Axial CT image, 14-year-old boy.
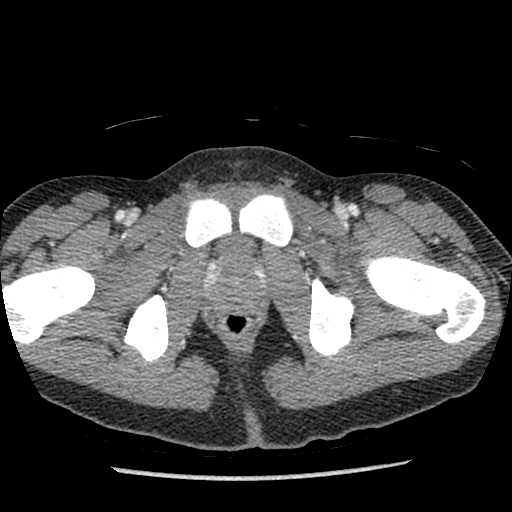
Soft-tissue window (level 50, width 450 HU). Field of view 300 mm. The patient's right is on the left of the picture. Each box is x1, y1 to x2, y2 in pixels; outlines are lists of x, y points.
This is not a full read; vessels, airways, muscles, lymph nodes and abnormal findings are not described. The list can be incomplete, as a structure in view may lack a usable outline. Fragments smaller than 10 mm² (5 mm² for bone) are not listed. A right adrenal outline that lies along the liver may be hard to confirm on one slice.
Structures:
Bladder: x1=216 y1=234 x2=256 y2=256
Rectum: x1=215 y1=310 x2=259 y2=343
Prostate gland: outline [231, 255, 249, 256, 262, 264, 266, 274, 267, 289, 258, 305, 226, 308, 214, 307, 207, 301, 204, 295, 204, 279, 208, 268, 215, 260]
Upper right femur: outline [64, 268, 78, 268, 91, 275, 94, 288, 90, 299, 76, 309, 44, 324, 37, 339, 22, 343, 16, 341, 2, 290, 20, 279]
Upper left femur: outline [385, 257, 412, 260, 455, 272, 468, 280, 485, 301, 483, 316, 471, 334, 459, 341, 446, 342, 437, 334, 437, 328, 450, 320, 443, 309, 435, 314, 423, 314, 394, 305, 380, 296, 363, 261]
Remaining bones: x1=124 y1=295 x2=168 y2=361; x1=185 y1=199 x2=231 y2=247; x1=239 y1=195 x2=291 y2=246; x1=309 y1=279 x2=353 y2=356
Body surface (skin): outline [227, 146, 273, 148, 336, 176, 375, 172, 421, 176, 441, 184, 464, 201, 511, 254, 510, 298, 491, 355, 475, 385, 455, 399, 385, 427, 294, 449, 243, 451, 195, 449, 116, 431, 48, 400, 37, 388, 23, 362, 1, 302, 3, 212, 25, 191, 48, 180, 80, 175, 147, 178, 193, 152]